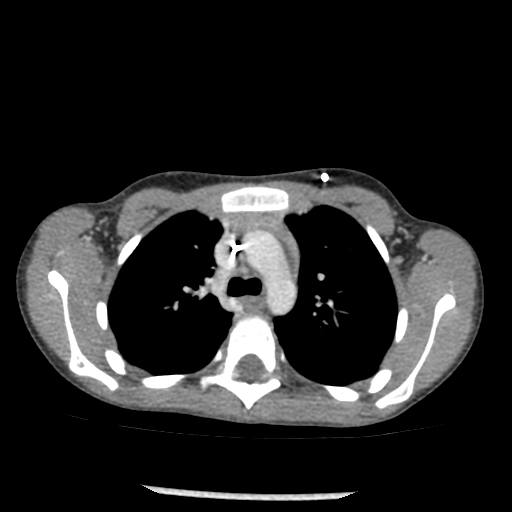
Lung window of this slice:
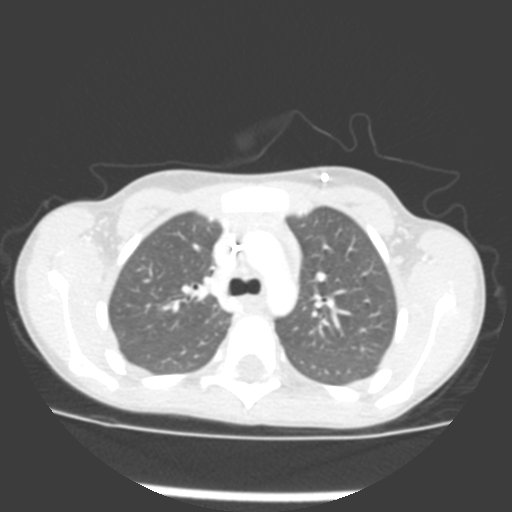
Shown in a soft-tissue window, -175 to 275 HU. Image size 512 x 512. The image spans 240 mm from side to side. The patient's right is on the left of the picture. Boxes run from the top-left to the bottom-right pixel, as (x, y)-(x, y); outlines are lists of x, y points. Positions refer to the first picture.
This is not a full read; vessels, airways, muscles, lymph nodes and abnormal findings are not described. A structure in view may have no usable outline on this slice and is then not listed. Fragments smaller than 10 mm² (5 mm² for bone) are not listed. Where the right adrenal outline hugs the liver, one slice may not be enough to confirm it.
Transverse CT slice, 7-year-old girl, IV and oral contrast given.
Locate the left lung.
Outline (318, 206) (340, 210) (364, 230) (385, 264) (396, 299) (393, 337) (377, 369) (371, 375) (345, 385) (321, 383) (300, 373) (289, 362) (274, 329) (274, 319) (293, 308) (299, 289) (301, 253) (286, 218) (304, 215).
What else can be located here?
Spinal canal: outline (247, 354) (253, 354) (256, 356) (263, 365) (263, 372) (261, 376) (252, 382) (242, 380) (237, 373) (237, 365) (239, 360)
Right lung: outline (187, 211) (195, 211) (210, 221) (218, 222) (222, 231) (213, 246) (212, 274) (206, 276) (196, 289) (188, 285) (181, 289) (199, 299) (210, 294) (231, 314) (231, 322) (225, 337) (206, 364) (186, 373) (154, 374) (129, 362) (121, 353) (110, 325) (108, 302) (120, 270) (141, 241) (171, 217)
Esophagus: (245, 296)-(264, 309)
Bones: outline (52, 270) (55, 270) (60, 274) (68, 284) (68, 317) (75, 340) (81, 353) (98, 369) (115, 380) (117, 383) (117, 387) (115, 389) (111, 390) (98, 379) (86, 375) (79, 375) (70, 368) (69, 362) (71, 357) (71, 350) (65, 325) (62, 299) (59, 292) (49, 282) (47, 277) (48, 273); (96, 302)-(107, 329); (105, 350)-(125, 374); (118, 235)-(140, 263); (143, 375)-(182, 388); outline (253, 317) (263, 320) (270, 329) (274, 341) (275, 366) (271, 371) (268, 371) (257, 355) (247, 353) (237, 361) (231, 378) (234, 381) (247, 384) (264, 384) (275, 378) (279, 385) (247, 408) (242, 400) (227, 388) (217, 383) (207, 383) (204, 386) (202, 379) (218, 375) (223, 371) (232, 331) (241, 320); outline (245, 187) (266, 187) (282, 190) (288, 196) (288, 205) (282, 210) (224, 211) (222, 208) (222, 196) (225, 193); (326, 386)-(358, 401); (367, 226)-(388, 261); (369, 369)-(391, 392); outline (447, 293) (454, 297) (455, 305) (451, 309) (444, 312) (438, 320) (431, 347) (414, 378) (412, 392) (406, 399) (400, 402) (392, 403) (382, 408) (378, 407) (376, 405) (376, 402) (399, 387) (407, 379) (418, 363) (428, 342) (433, 324) (435, 306) (438, 301); (396, 309)-(407, 341)
Skin surface: outline (313, 168) (344, 168) (374, 178) (411, 213) (459, 234) (470, 245) (479, 262) (483, 308) (469, 350) (441, 384) (399, 415) (374, 425) (334, 429) (240, 424) (125, 409) (101, 401) (70, 383) (50, 364) (33, 340) (18, 304) (16, 274) (29, 238) (54, 211) (71, 204) (107, 198) (142, 178) (162, 172) (254, 175)